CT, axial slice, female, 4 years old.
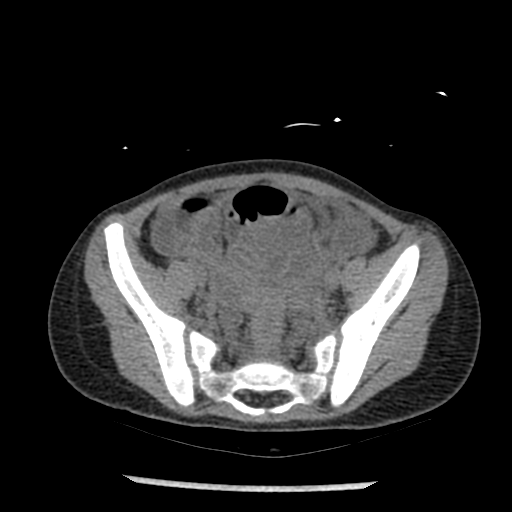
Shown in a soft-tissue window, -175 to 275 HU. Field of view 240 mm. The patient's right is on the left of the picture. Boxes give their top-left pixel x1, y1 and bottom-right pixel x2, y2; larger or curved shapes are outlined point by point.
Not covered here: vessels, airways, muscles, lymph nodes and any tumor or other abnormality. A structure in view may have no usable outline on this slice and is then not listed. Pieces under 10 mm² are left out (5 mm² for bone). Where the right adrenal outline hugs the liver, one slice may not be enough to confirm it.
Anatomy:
The small intestine is at outline [253, 183, 273, 184, 311, 197, 337, 198, 354, 206, 369, 219, 374, 232, 374, 246, 366, 253, 338, 257, 319, 280, 297, 288, 278, 288, 263, 283, 228, 257, 201, 260, 167, 256, 155, 249, 150, 227, 164, 199, 180, 193, 224, 192]; 35.5 cm². Large intestine: x1=246 y1=287 x2=284 y2=311; 1.3 cm². Rectum: x1=250 y1=307 x2=284 y2=354; 2.9 cm². Bones at outline [113, 223, 122, 227, 127, 255, 147, 294, 160, 310, 185, 326, 182, 334, 184, 355, 193, 383, 193, 401, 187, 405, 178, 402, 169, 392, 149, 334, 113, 278, 104, 231]; outline [193, 331, 215, 345, 215, 352, 209, 362, 210, 371, 214, 373, 235, 372, 250, 364, 259, 363, 281, 366, 295, 374, 316, 373, 318, 361, 315, 347, 332, 335, 335, 338, 333, 361, 329, 370, 320, 374, 326, 379, 324, 389, 311, 404, 294, 403, 280, 413, 271, 410, 291, 402, 296, 396, 287, 389, 239, 388, 230, 393, 246, 406, 264, 411, 257, 415, 243, 412, 223, 399, 215, 400, 200, 385, 201, 374, 191, 354, 190, 334]; outline [412, 245, 417, 247, 419, 255, 412, 284, 380, 330, 354, 389, 343, 402, 335, 405, 331, 399, 331, 386, 343, 339, 341, 327, 371, 297, 400, 255]. Skin surface at outline [252, 158, 295, 160, 320, 166, 354, 182, 388, 204, 430, 220, 447, 235, 469, 273, 481, 318, 473, 366, 454, 395, 426, 413, 375, 429, 269, 432, 190, 427, 157, 421, 93, 401, 68, 382, 50, 346, 48, 308, 62, 263, 82, 231, 107, 208, 163, 180, 210, 164].